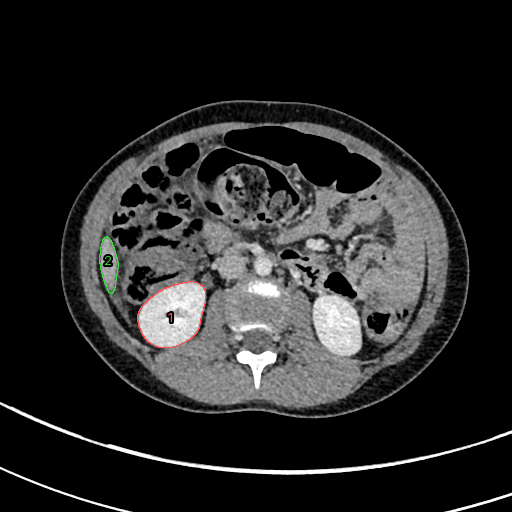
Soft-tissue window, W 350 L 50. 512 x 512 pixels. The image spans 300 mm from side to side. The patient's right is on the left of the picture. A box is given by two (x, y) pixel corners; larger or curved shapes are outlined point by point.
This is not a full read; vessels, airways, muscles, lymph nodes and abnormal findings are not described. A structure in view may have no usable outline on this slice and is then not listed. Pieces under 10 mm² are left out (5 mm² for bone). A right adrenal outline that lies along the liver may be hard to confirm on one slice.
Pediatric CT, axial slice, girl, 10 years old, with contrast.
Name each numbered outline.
1: right kidney
2: liver
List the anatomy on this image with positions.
- Liver: (99, 236)-(118, 293)
- Large intestine: outline (268, 124) (299, 128) (347, 144) (377, 163) (382, 172) (365, 189) (345, 195) (330, 187) (315, 187) (290, 166) (287, 167) (284, 171) (303, 196) (303, 203) (298, 213) (280, 227) (241, 228) (202, 209) (201, 240) (207, 254) (206, 266) (188, 279) (159, 288) (137, 305) (126, 302) (118, 286) (122, 257) (108, 227) (112, 208) (126, 184) (152, 160) (181, 144) (234, 128); (361, 287)-(413, 347)
- Right kidney: outline (188, 281) (199, 283) (205, 290) (205, 303) (197, 332) (187, 341) (173, 347) (158, 347) (151, 344) (144, 338) (138, 326) (139, 309) (150, 297) (163, 288)
- Small intestine: (202, 218)-(242, 255); outline (384, 173) (405, 193) (423, 231) (425, 267) (417, 303) (414, 306) (376, 284) (362, 293) (357, 306) (336, 293) (311, 292) (298, 270) (279, 264) (278, 250) (292, 247) (338, 263) (352, 260) (366, 241) (391, 250) (396, 233) (390, 216) (385, 212) (375, 221) (359, 225) (344, 239) (316, 233) (276, 245) (269, 237) (302, 222) (314, 208) (317, 190) (329, 189) (342, 196) (354, 196) (369, 188)
- Spinal canal: (243, 327)-(270, 352)
- Left kidney: (312, 294)-(361, 356)
- Skeleton: outline (244, 350) (253, 354) (261, 354) (265, 351) (270, 351) (276, 355) (276, 358) (272, 363) (266, 364) (263, 367) (260, 374) (259, 385) (257, 387) (254, 383) (254, 375) (250, 365) (247, 363) (240, 362) (236, 357) (241, 351); (240, 324)-(265, 330); (248, 282)-(279, 295)
- Outer skin contour: outline (227, 100) (304, 102) (353, 116) (406, 151) (432, 177) (451, 204) (463, 231) (469, 261) (463, 312) (438, 355) (409, 383) (385, 399) (350, 413) (320, 418) (264, 411) (187, 413) (156, 401) (129, 385) (96, 353) (76, 326) (62, 288) (60, 252) (68, 214) (84, 185) (115, 153) (145, 132) (192, 108)